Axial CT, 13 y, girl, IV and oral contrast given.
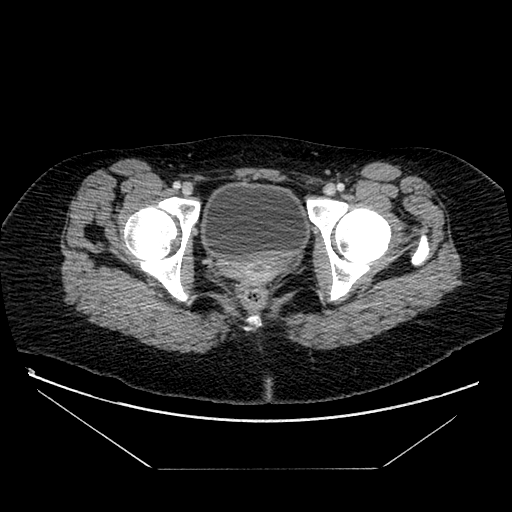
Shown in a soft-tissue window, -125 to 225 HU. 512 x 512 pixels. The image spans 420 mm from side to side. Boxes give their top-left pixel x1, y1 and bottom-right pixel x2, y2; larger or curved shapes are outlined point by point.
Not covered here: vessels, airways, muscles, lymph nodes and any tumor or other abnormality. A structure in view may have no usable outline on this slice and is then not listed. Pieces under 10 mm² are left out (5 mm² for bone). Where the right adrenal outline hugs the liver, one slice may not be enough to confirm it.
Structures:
The urinary bladder is at outline [231, 183, 276, 186, 291, 191, 307, 217, 309, 233, 304, 247, 288, 257, 225, 260, 210, 255, 201, 238, 204, 210, 210, 196]; about 48.3 cm² on this slice. Rectum: x1=234 y1=284 x2=269 y2=313; about 5.6 cm² on this slice. Uterus and cervix at x1=218 y1=259 x2=290 y2=283; about 8.7 cm² on this slice. The right femoral head is at x1=124 y1=208 x2=176 y2=260; about 14.4 cm² on this slice. Left femoral head: x1=335 y1=208 x2=390 y2=263; outline [423, 236, 425, 236, 427, 239, 428, 252, 419, 263, 414, 264, 411, 259, 418, 249, 421, 238]; about 18.1 cm² on this slice. The other bones are at outline [171, 197, 193, 200, 199, 204, 198, 216, 191, 227, 180, 265, 180, 283, 187, 296, 185, 300, 173, 296, 155, 276, 145, 271, 140, 265, 144, 260, 155, 261, 164, 257, 169, 258, 180, 248, 182, 237, 180, 220, 175, 214, 164, 212, 159, 206, 162, 200]; outline [309, 199, 328, 199, 347, 204, 346, 213, 331, 229, 329, 235, 331, 248, 342, 260, 367, 264, 369, 266, 369, 269, 362, 274, 342, 296, 334, 300, 331, 299, 330, 295, 332, 274, 329, 257, 322, 234, 309, 217, 307, 209, 307, 201]. Outer skin contour at outline [233, 134, 283, 136, 366, 150, 433, 148, 457, 156, 482, 171, 499, 186, 510, 221, 510, 289, 498, 329, 399, 383, 338, 401, 309, 405, 292, 402, 247, 407, 164, 397, 134, 389, 111, 377, 21, 351, 2, 296, 0, 239, 2, 222, 29, 186, 55, 164, 85, 152, 192, 142].